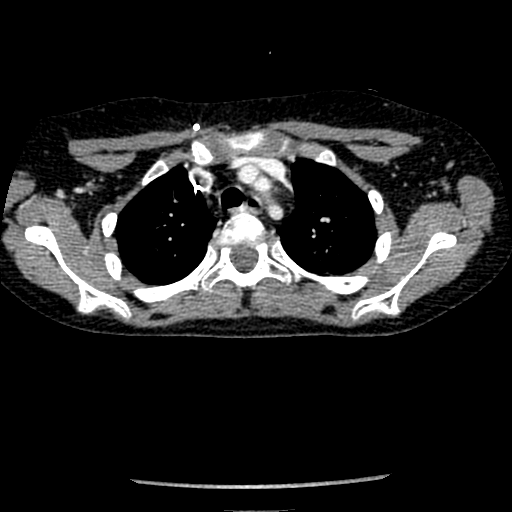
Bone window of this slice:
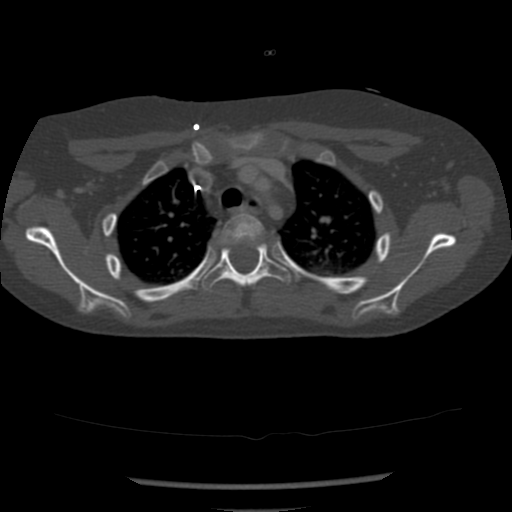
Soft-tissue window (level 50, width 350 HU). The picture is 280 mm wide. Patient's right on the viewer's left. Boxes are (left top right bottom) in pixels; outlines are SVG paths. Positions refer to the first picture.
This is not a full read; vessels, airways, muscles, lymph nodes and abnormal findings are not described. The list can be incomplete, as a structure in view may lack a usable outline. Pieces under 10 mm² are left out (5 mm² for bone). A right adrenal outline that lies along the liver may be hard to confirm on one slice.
CT, axial slice, girl, 9 years old.
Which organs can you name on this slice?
Spinal canal, right lung, left lung and esophagus.
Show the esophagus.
At (240 196 262 214).
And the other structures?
- Spinal canal: (231 246 256 270)
- Right lung: outline M175 168L185 171L193 196H201L207 215L214 220L213 228L200 261L189 272L166 283L145 281L128 268L120 252L118 219L144 189Z
- Left lung: outline M301 160L336 170L367 199L375 237L362 263L354 267L334 265L328 257L332 247L329 243L323 249L325 258L320 257L316 262L311 260L306 267L294 260L284 247L279 231L296 210L292 166Z with a hole M321 215H329L332 221L327 225L321 224L317 220Z with a hole M312 226L318 231L314 240L309 237Z
- Bones: outline M32 226H43L48 228L53 234L62 259L68 268L93 288L120 299L125 303L131 315L129 317H124L113 307L104 303L97 305L90 311L80 310L79 305L81 295L78 285L64 271L54 254L47 247L26 239L25 231L27 228Z; (102 213 116 236); (105 253 121 279); outline M277 241L287 256L310 274L321 277L364 276L367 280L355 291L339 293L311 277L300 274L297 278L294 272L285 266L291 275L287 283L266 276L254 284L242 286L225 278L205 289L200 279L196 288L184 289L163 300L151 302L141 299L135 293L139 288L166 286L182 280L201 263L209 246L215 252V259L210 269L220 260L222 248H229L228 255L232 265L238 272L246 274L255 267L259 255L256 246L262 243L267 246V256L282 266L283 264L272 254V247Z; (142 161 167 184); (192 142 212 163); (221 212 263 242); (230 132 261 149); (316 150 335 164); outline M438 232L451 234L455 237L456 242L448 248H439L433 251L407 280L397 296L396 304L398 311L395 313H387L382 310L373 309L359 318L353 317L350 309L355 304L361 300L383 294L397 285L419 263L425 253L431 237Z; (368 190 383 213); (375 232 390 262)
- Skin surface: outline M322 90L366 92L441 116L463 128L483 147L495 167L510 213L511 240L510 262L483 289L431 321L392 335L222 338L127 336L83 331L38 313L1 285V211L22 152L34 129L44 119L132 97L216 102Z